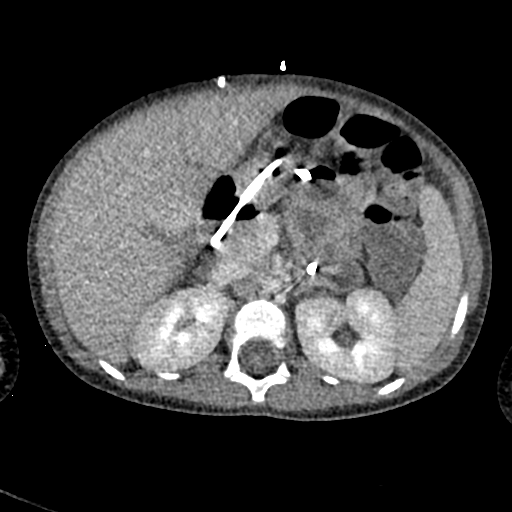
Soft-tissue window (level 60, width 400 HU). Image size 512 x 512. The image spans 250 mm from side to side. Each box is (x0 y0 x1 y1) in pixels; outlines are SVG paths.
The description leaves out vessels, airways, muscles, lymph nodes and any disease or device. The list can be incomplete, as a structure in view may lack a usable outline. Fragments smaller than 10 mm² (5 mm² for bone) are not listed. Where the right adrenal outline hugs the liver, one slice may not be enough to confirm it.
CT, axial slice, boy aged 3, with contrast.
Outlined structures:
| Structure | Location |
|---|---|
| Liver | outline M260 89H284L295 93L264 125L238 161L219 170L210 179L193 221L185 230L169 233L153 225L147 228L176 252L178 270L169 285L136 318L129 335L128 359L115 361L98 354L78 338L68 321L53 262L55 215L74 171L104 138L144 114L206 96Z |
| Right kidney | outline M197 287L213 288L227 301L223 329L214 347L199 361L186 367L155 370L142 365L134 356L131 345L133 331L140 317L167 294Z |
| Duodenum | outline M222 172L233 173L248 194L262 201L265 206V214L259 219L239 223L221 255L214 261L204 262L198 257L205 238L198 221V209L207 188L213 179Z |
| Pancreas | (225 215 277 264) |
| Stomach | (241 141 299 197) |
| Spinal canal | (242 341 275 372) |
| Large intestine | outline M305 93L330 96L348 109L386 118L397 124L402 132L385 144L371 161L360 150L335 141L318 144L277 133L272 127L277 113L291 99Z; outline M369 201L385 204L398 216L415 224L421 231L424 242L423 253L413 278L402 291H384L376 286L370 275L368 254L360 231V213Z |
| Small intestine | outline M405 132L415 138L423 152L424 177L415 216H404L378 199L365 201L358 211L360 247L357 259L363 272L362 283L350 291L338 293L321 285L296 280L294 250L283 216L286 189L295 164L303 159L329 163L340 149L357 151L372 163L387 145Z |
| Left kidney | outline M364 288L377 290L386 298L396 322L393 368L383 379L369 383L345 379L314 364L301 346L295 317L297 305L305 299L329 297L344 304L349 293Z |
| Spleen | outline M425 185L434 187L449 209L458 239L462 273L455 307L441 340L421 363L399 373L396 368V308L426 261V239L419 208L420 192Z |
| Bones | (101 362 121 378); (161 373 175 379); outline M255 300L270 302L282 313L284 320L280 334L282 344L278 346L271 339L260 335L248 338L237 351L239 369L255 380L274 374L282 365L288 372L285 381L271 385L260 401H256L252 397L250 390L244 384L230 379L225 374L232 357L233 339L236 334V317L245 305Z; (326 376 335 383); (381 379 402 393); (452 297 467 332) |
| Skin surface | (1 317 19 397); outline M232 72H297L339 80L378 94L432 130L466 168L479 193L487 221L491 244V286L483 323L469 356L436 391L388 411L333 421L197 415L142 405L93 387L75 375L46 340L30 293L26 248L34 207L52 169L87 130L123 104L165 86Z; outline M509 354L510 358L504 367L503 374L501 377V397L505 407L510 413V417L504 412L498 399V376L502 363Z |